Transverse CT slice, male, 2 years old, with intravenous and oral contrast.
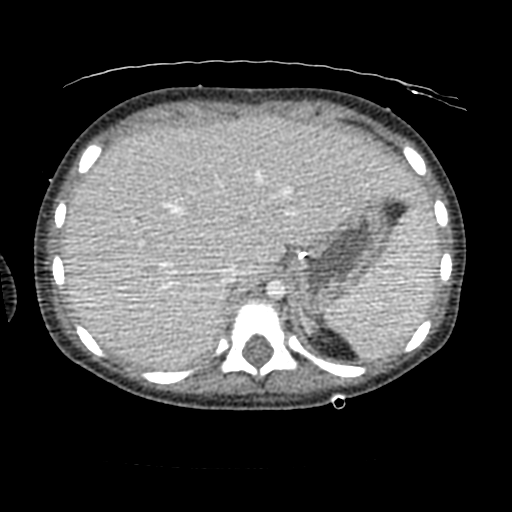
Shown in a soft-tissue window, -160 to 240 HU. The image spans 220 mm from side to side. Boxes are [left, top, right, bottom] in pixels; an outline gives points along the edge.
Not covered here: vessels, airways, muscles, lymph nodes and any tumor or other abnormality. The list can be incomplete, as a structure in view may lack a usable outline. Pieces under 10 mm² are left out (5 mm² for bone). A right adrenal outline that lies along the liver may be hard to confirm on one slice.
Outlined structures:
- Spinal canal: [242, 334, 273, 366]
- Liver: outline 258,113 307,120 370,140 396,157 416,176 428,192 432,206 397,197 379,197 354,211 321,241 309,246 288,247 264,277 241,286 227,301 221,327 212,345 191,363 157,368 114,355 87,328 70,297 65,271 65,236 76,192 108,151 138,132 162,126 204,126
- Spleen: outline 412,207 427,210 435,221 438,264 429,304 419,326 397,354 385,360 365,361 324,319 325,310 330,302 370,269 400,217
- Stomach: outline 374,200 383,206 387,214 387,232 382,247 355,282 320,309 309,310 298,287 294,262 296,254 323,242 352,215
- Left adrenal gland: [297, 304, 318, 334]
- Skeleton: [52, 256, 64, 284]; [55, 203, 66, 227]; [77, 326, 102, 355]; [79, 145, 100, 172]; [143, 371, 190, 384]; [216, 338, 227, 353]; outline 252,302 268,305 276,313 279,327 284,336 283,345 295,362 293,368 272,369 262,375 260,369 270,360 274,349 264,335 253,333 244,343 241,354 256,372 253,374 242,369 230,371 222,369 233,344 232,331 239,310; outline 292,336 296,338 300,345 308,353 316,358 334,364 360,367 363,368 364,371 359,375 352,377 343,377 333,374 319,366 304,354 293,349 288,343 290,337; [404, 147, 425, 174]; [406, 321, 430, 351]; [434, 200, 447, 225]; [440, 254, 451, 280]
- Outer skin contour: [0, 269, 6, 289]; outline 175,86 326,88 377,103 410,125 443,168 455,193 464,227 465,267 461,293 455,322 445,342 406,373 366,393 316,407 269,411 196,409 153,401 105,381 65,355 51,337 32,290 34,233 48,184 74,141 102,114 139,94